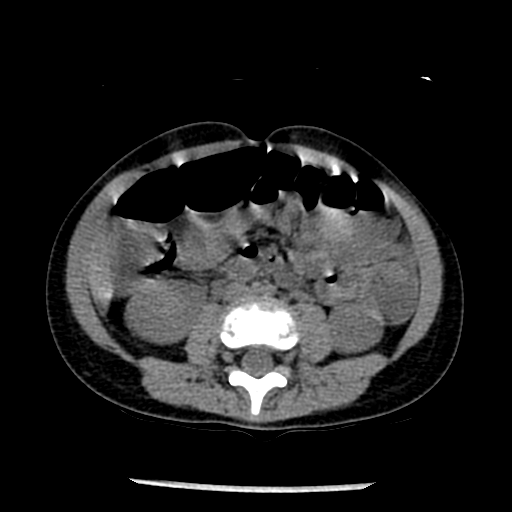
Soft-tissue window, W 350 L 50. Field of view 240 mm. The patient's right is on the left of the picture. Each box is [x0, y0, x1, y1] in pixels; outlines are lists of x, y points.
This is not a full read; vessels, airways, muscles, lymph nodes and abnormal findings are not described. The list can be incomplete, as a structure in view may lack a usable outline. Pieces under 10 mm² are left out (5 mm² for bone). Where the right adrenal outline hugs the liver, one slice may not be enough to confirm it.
Axial CT image, 4-year-old female.
On this slice:
Liver: [88, 226, 112, 308]; 3.2 cm²
Small intestine: outline 271,145 298,148 352,166 375,182 391,199 407,227 418,269 419,298 411,318 403,323 388,322 376,303 354,292 348,274 337,265 325,267 296,289 277,285 264,272 242,282 232,279 217,267 200,271 178,268 181,261 181,245 175,224 178,217 185,213 213,217 239,204 262,177; 53.2 cm²
Large intestine: outline 262,143 266,145 263,170 249,192 231,207 212,215 183,211 169,221 133,222 171,224 178,245 178,261 169,271 146,279 121,296 115,295 106,218 120,219 109,212 117,197 137,179 165,164; [311, 268, 352, 304]; 27.9 cm²
Right kidney: outline 163,277 198,281 207,288 207,295 188,334 174,343 157,345 142,341 128,329 124,311 126,302 133,292 148,282; 9.6 cm²
Left kidney: outline 347,299 365,300 374,305 383,317 385,323 383,336 379,343 368,351 357,354 341,354 336,352 330,344 328,335 330,310 337,303; 5.9 cm²
Bones: [221, 305, 297, 349]; outline 235,371 244,372 256,379 262,378 270,372 276,372 282,375 285,378 286,382 282,386 271,387 263,395 258,412 253,413 249,392 242,385 233,385 230,383 229,377 231,373
Skin surface: outline 196,122 221,122 253,140 261,140 288,126 328,130 372,154 435,213 449,235 459,262 463,282 463,323 447,370 424,395 402,409 347,427 323,431 246,431 205,422 176,425 127,411 97,395 72,372 54,342 46,313 46,272 56,235 76,201 115,162 163,132